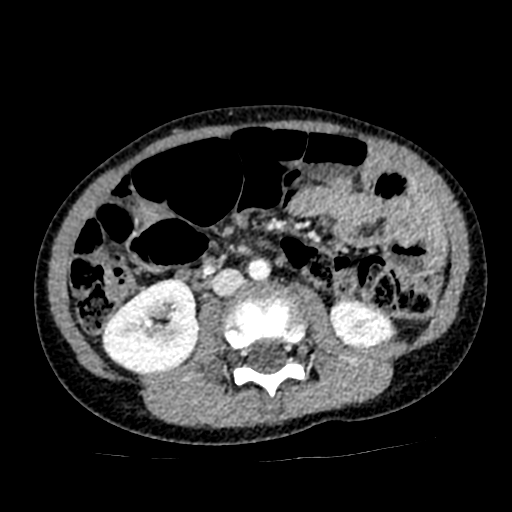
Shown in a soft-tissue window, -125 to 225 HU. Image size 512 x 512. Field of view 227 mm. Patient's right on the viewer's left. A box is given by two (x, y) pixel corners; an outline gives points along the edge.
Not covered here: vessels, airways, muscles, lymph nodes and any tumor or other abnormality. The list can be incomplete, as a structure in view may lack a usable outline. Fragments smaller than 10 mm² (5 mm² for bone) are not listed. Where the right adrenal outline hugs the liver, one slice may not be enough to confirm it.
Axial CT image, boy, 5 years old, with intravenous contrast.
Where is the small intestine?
Outline (125, 173) (127, 175) (131, 189) (137, 197) (167, 210) (170, 214) (153, 217) (138, 227) (134, 213) (130, 206) (123, 201) (110, 197) (109, 195) (111, 185); outline (252, 124) (355, 135) (393, 157) (421, 183) (443, 216) (449, 238) (445, 268) (432, 270) (421, 280) (411, 280) (392, 257) (379, 248) (359, 248) (335, 238) (330, 219) (288, 215) (282, 201) (286, 192) (285, 174) (289, 167) (271, 150) (261, 160) (245, 160) (230, 136) (230, 130).
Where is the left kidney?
Outline (344, 300) (363, 302) (384, 314) (393, 324) (394, 335) (383, 345) (371, 349) (354, 347) (345, 343) (336, 333) (330, 318) (333, 306).
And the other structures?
- Large intestine: outline (211, 134) (227, 136) (245, 162) (259, 163) (270, 153) (284, 165) (287, 169) (282, 174) (280, 203) (269, 212) (254, 211) (247, 231) (229, 216) (211, 227) (195, 225) (211, 239) (210, 250) (198, 262) (155, 275) (131, 261) (129, 267) (135, 279) (132, 295) (110, 314) (98, 334) (88, 335) (78, 323) (67, 279) (68, 255) (80, 226) (100, 204) (108, 200) (128, 208) (137, 230) (159, 218) (180, 220) (182, 218) (168, 207) (145, 199) (134, 191) (129, 177) (130, 166) (150, 154); outline (282, 236) (293, 236) (347, 256) (384, 254) (409, 282) (423, 282) (433, 272) (443, 272) (443, 286) (433, 314) (427, 319) (404, 319) (363, 299) (329, 297) (286, 266) (278, 245)
- Right kidney: outline (167, 279) (183, 282) (192, 293) (198, 327) (196, 345) (189, 357) (171, 370) (141, 373) (128, 369) (105, 351) (102, 345) (104, 328) (113, 314) (140, 292)
- Bones: outline (277, 301) (287, 308) (288, 316) (286, 328) (289, 331) (299, 329) (301, 331) (299, 339) (289, 341) (282, 336) (260, 337) (242, 347) (235, 347) (229, 342) (226, 335) (230, 331) (237, 331) (239, 329) (235, 316) (238, 309) (244, 303) (251, 302) (265, 308); outline (288, 364) (299, 365) (303, 370) (303, 376) (301, 378) (285, 378) (278, 384) (275, 391) (272, 394) (269, 393) (263, 386) (254, 381) (237, 383) (234, 379) (234, 372) (238, 368) (250, 368) (261, 374) (272, 374) (279, 371)
- Skin surface: outline (257, 105) (318, 108) (385, 128) (423, 148) (452, 174) (473, 207) (485, 251) (486, 294) (474, 339) (461, 362) (439, 386) (421, 399) (379, 417) (329, 422) (278, 439) (226, 446) (166, 442) (120, 428) (88, 410) (68, 392) (43, 350) (36, 324) (34, 278) (46, 231) (64, 200) (88, 174) (144, 134) (197, 112)